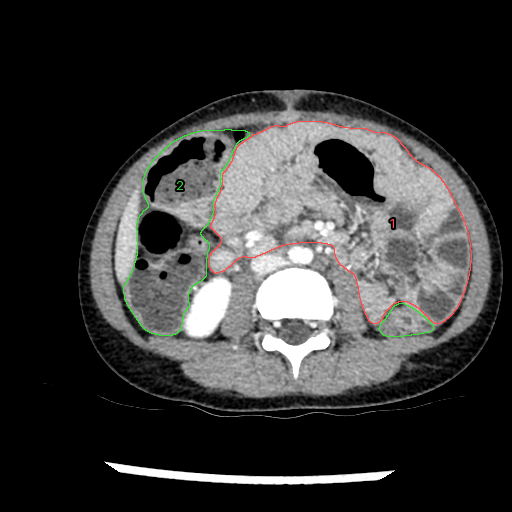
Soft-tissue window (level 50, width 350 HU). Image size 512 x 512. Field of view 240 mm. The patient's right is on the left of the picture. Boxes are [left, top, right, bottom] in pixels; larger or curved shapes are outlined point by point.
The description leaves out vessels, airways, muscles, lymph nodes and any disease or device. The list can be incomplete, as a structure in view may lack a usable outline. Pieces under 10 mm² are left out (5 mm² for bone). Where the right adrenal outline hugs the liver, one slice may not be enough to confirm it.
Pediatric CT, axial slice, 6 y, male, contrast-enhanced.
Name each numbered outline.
1: small bowel
2: large bowel
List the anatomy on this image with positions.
Liver: outline 135,188 138,188 139,190 135,219 135,253 131,268 125,281 122,283 116,270 116,242 122,213 128,198. Small bowel: outline 296,121 322,121 391,134 413,158 441,178 463,217 471,250 465,290 457,308 448,318 434,323 414,305 399,301 385,312 379,322 370,322 360,302 354,275 339,264 333,247 326,243 286,244 255,257 240,257 220,272 214,273 210,269 209,255 221,241 210,227 215,214 214,204 222,186 222,173 232,160 236,147 271,126 285,126. Large bowel: outline 224,129 245,130 249,135 236,144 220,172 213,213 200,233 209,243 206,276 189,291 189,306 183,314 181,329 172,335 151,333 140,325 123,293 123,285 137,254 136,223 148,206 142,191 144,173 153,159 174,140 201,130; outline 398,303 404,303 418,311 433,325 433,329 429,332 403,336 383,335 378,328 392,307. The right kidney is at outline 217,275 224,276 231,284 230,296 225,312 215,329 208,336 191,337 184,331 184,317 192,304 197,290. Bone: outline 292,268 313,271 325,280 335,300 332,313 327,319 284,317 274,321 265,318 260,313 255,304 260,287 276,274; outline 321,333 324,333 327,336 329,343 322,349 314,349 308,352 302,358 296,374 293,371 290,361 285,355 277,350 267,350 262,345 262,341 267,335 278,338 287,344 296,346. Body surface (skin) at outline 282,89 343,94 405,120 436,141 461,165 487,204 501,249 499,307 493,327 478,354 443,385 411,399 370,407 234,413 193,407 150,395 115,373 94,347 80,307 78,265 88,221 113,175 147,141 202,106 243,92.